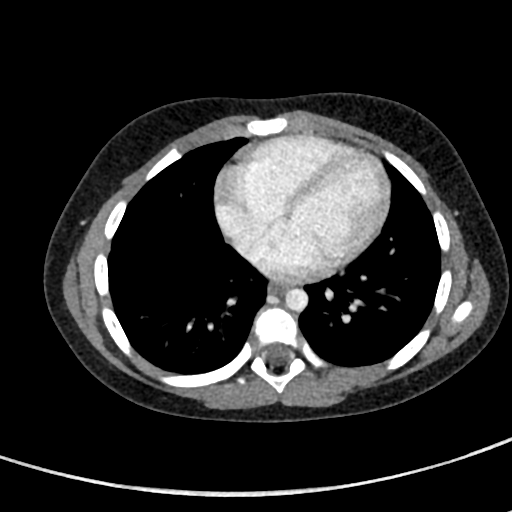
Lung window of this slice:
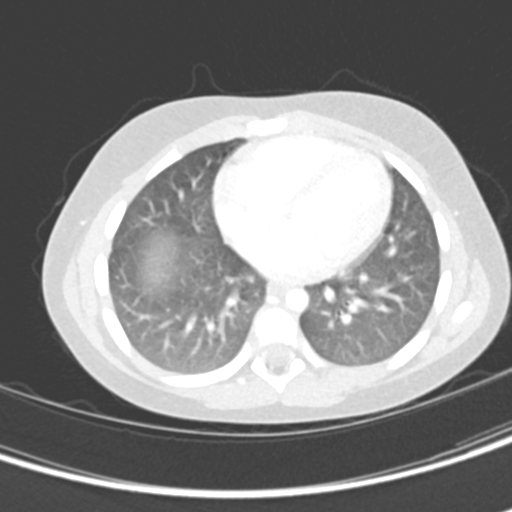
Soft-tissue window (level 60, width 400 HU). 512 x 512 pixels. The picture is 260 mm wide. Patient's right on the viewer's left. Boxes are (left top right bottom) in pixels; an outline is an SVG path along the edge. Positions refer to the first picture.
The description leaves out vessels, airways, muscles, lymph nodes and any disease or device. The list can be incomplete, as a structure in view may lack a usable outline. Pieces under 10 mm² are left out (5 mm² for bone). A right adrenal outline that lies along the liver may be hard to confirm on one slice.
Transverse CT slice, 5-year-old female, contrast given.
Outlined structures:
[{"structure": "right lung", "location": ["outline M235 138H242L244 142L219 168L213 181L211 206L223 242L265 281L263 302L253 315L241 347L227 362L196 371L167 369L135 348L118 318L108 275L112 241L129 204L154 177L197 148Z with a hole M157 255L162 259L159 267L164 275L154 280L149 274L154 268L150 259Z with a hole M234 292L239 300L230 309L233 315L223 320L224 334H210L204 319H212L217 326L225 300Z with a hole M193 315L196 317L194 327L184 335L185 324Z"]},
{"structure": "heart", "location": ["outline M287 134L328 138L367 151L384 168L390 187L383 222L370 243L334 273L305 283L278 281L255 267L223 235L214 204L218 174L240 149L256 140Z"]},
{"structure": "vertebral canal", "location": ["(266 343 291 365)"]},
{"structure": "esophagus", "location": ["(269 283 287 294)"]},
{"structure": "left lung", "location": ["outline M390 169H395L419 195L435 229L439 247V278L433 301L415 334L387 357L371 363H336L316 351L300 326V317L310 306L307 288L334 278L350 280L352 271L380 241L392 207L394 184Z with a hole M390 234L394 236L397 251L389 258L385 252L390 245L387 241Z with a hole M361 271L370 278L361 285L357 279Z with a hole M386 283L391 286V293L404 299L403 310L395 300L370 293L372 288Z with a hole M325 285L336 293V300L331 304L321 293Z with a hole M346 285L369 303L381 301L391 311L385 314L371 306L354 314L352 322L344 326L335 314L347 303L348 296L343 291Z"]},
{"structure": "bone", "location": ["(94 256 107 293)", "outline M106 310H109L114 314L127 339L128 349L126 351L121 349L116 343L105 324L103 313Z", "(105 203 124 236)", "(150 151 178 175)", "outline M246 346H248L250 349L249 357L236 371L224 379L206 385H199L194 387L172 385L167 381L168 378L173 376H192L217 370L232 361Z", "(249 118 285 135)", "outline M256 359L261 360L266 371L272 376L285 375L289 371L291 364L295 360H300L303 364V367L279 390L253 369L252 364Z", "(256 308 295 343)", "(304 348 318 364)", "outline M390 155L398 158L416 175L423 187L421 190L416 188L391 163L388 157Z", "outline M422 332H425L427 334V338L422 346L404 363L396 367H392L390 363L396 354Z", "(434 214 449 247)", "(436 273 451 309)", "(454 303 470 320)"]},
{"structure": "body surface (skin)", "location": ["outline M324 92L366 94L404 104L429 119L455 148L510 262V307L486 346L451 377L407 401L366 413L304 421L259 423L181 417L138 405L100 382L62 337L50 315L44 293V262L50 238L66 203L99 151L129 122L165 104L194 98H272Z"]}]